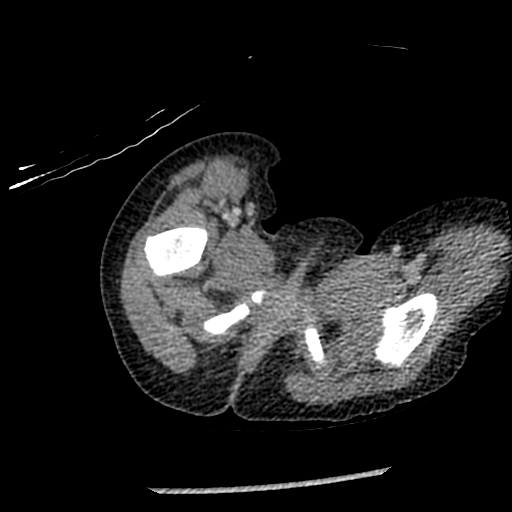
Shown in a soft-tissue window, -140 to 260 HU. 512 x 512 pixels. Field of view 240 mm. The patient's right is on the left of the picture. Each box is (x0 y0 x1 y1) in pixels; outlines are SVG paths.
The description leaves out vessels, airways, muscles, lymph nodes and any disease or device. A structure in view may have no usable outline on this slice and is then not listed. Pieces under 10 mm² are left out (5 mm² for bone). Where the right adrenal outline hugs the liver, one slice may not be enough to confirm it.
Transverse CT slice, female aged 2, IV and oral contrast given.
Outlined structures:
| Label | Position |
|---|---|
| Right proximal femur | outline M182 226L206 230L207 241L201 258L196 264L184 271L159 276L151 269L146 259L144 253L145 240L152 234Z |
| Left proximal femur | outline M430 292L437 295L436 311L431 325L418 346L399 363H392L381 357L379 345L384 332L386 309L417 294Z |
| Other bones | outline M244 303L247 306L249 312L243 318L239 319L227 327L223 333H212L204 327V323L211 318L230 312L235 307Z; (252 291 262 302); (305 328 323 360) |
| Skin surface | outline M228 131L258 135L275 149L277 158L271 181L276 214L265 224L269 233H274L283 221L317 216L339 218L364 236L356 252L366 255L381 231L443 200L484 196L498 201L510 212V290L496 315L474 337L460 368L445 385L391 410L339 423H264L226 414L198 416L156 401L137 385L117 351L102 302L100 261L106 236L130 192L156 163L188 142Z |